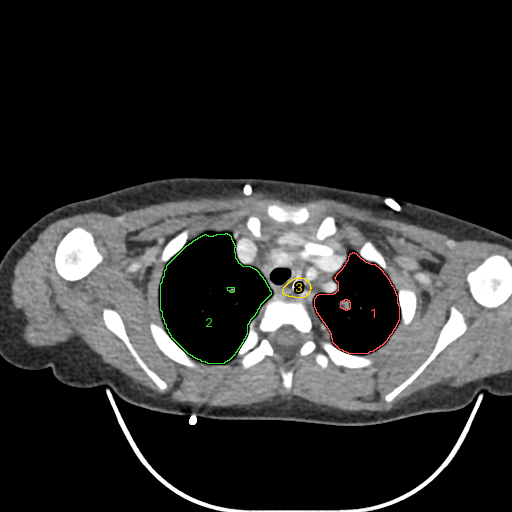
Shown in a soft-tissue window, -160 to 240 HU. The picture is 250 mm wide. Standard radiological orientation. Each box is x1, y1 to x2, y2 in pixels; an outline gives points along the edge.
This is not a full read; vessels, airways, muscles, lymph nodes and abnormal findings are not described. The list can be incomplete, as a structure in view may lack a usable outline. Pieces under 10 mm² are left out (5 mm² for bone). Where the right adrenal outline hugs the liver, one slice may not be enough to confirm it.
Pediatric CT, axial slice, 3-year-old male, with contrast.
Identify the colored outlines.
1: left lung
2: right lung
3: esophagus
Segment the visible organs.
- Right lung: outline [225, 233, 231, 236, 238, 262, 256, 269, 271, 294, 250, 320, 247, 334, 235, 354, 224, 363, 207, 363, 188, 354, 168, 332, 160, 310, 160, 283, 166, 265, 186, 245, 204, 234]
- Spinal canal: x1=274 y1=328 x2=300 y2=355
- Esophagus: x1=282 y1=277 x2=311 y2=297
- Left lung: outline [352, 252, 383, 271, 395, 290, 399, 305, 399, 320, 392, 333, 382, 345, 368, 353, 348, 353, 339, 349, 332, 342, 330, 332, 314, 307, 316, 295, 332, 294, 338, 289, 334, 277]
- Bones: x1=56 y1=228 x2=101 y2=279; outline [107, 310, 110, 310, 119, 316, 123, 324, 128, 342, 132, 349, 147, 368, 163, 382, 163, 387, 160, 387, 145, 371, 132, 353, 129, 346, 106, 325, 104, 320, 104, 313]; outline [153, 326, 160, 328, 182, 351, 189, 361, 188, 365, 172, 359, 162, 351, 152, 334]; x1=163 y1=234 x2=186 y2=259; outline [251, 332, 253, 332, 257, 337, 257, 345, 259, 345, 263, 341, 266, 341, 271, 347, 272, 351, 269, 355, 264, 356, 256, 363, 250, 366, 246, 366, 244, 364, 244, 358, 246, 355, 241, 351, 241, 348]; x1=248 y1=218 x2=259 y2=235; x1=261 y1=301 x2=310 y2=331; x1=269 y1=206 x2=307 y2=222; x1=284 y1=374 x2=291 y2=385; x1=301 y1=342 x2=313 y2=354; x1=317 y1=218 x2=334 y2=239; x1=317 y1=356 x2=327 y2=366; outline [327, 345, 332, 346, 345, 354, 362, 358, 366, 360, 367, 363, 360, 367, 348, 367, 345, 365, 338, 364, 334, 362, 329, 356, 326, 350]; x1=361 y1=244 x2=384 y2=265; outline [453, 310, 456, 310, 461, 315, 465, 325, 464, 331, 431, 359, 422, 370, 393, 398, 388, 399, 387, 396, 391, 392, 410, 379, 429, 359, 436, 346, 440, 333, 449, 320]; x1=400 y1=291 x2=415 y2=322; x1=468 y1=256 x2=511 y2=307
- Skin surface: outline [166, 178, 265, 178, 380, 194, 426, 206, 509, 236, 510, 395, 481, 391, 459, 411, 425, 413, 373, 425, 209, 419, 199, 415, 196, 418, 194, 414, 173, 415, 134, 407, 102, 387, 69, 385, 58, 379, 49, 367, 26, 369, 1, 361, 1, 253, 35, 222, 58, 208]